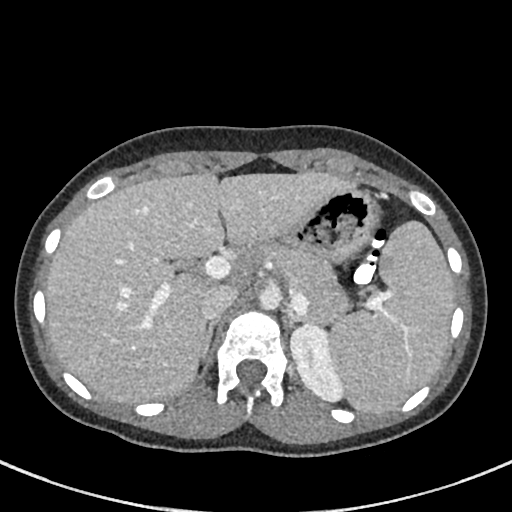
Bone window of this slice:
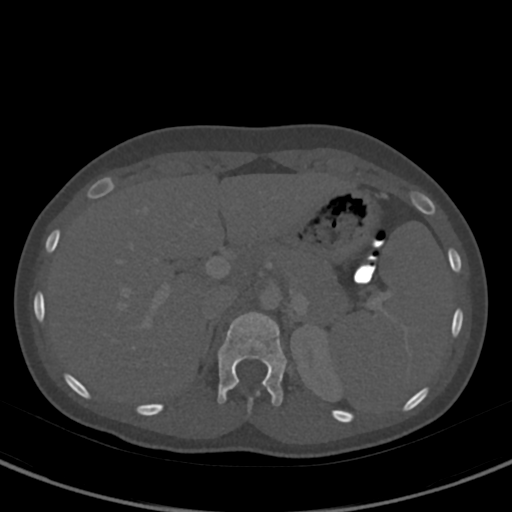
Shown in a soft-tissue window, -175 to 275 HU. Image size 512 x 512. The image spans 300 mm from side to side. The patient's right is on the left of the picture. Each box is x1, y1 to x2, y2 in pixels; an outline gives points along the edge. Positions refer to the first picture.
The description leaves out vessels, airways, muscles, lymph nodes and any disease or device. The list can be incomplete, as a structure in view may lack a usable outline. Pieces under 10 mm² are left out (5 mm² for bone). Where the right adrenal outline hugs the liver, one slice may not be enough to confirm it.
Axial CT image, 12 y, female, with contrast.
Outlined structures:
Liver: outline [300, 172, 321, 172, 354, 186, 327, 196, 282, 233, 259, 241, 221, 247, 202, 260, 201, 270, 206, 276, 235, 286, 239, 293, 219, 314, 207, 321, 196, 371, 181, 392, 149, 401, 110, 400, 94, 392, 60, 364, 52, 348, 48, 326, 46, 277, 66, 230, 85, 208, 121, 188, 149, 180, 212, 173, 220, 182, 239, 175]
Right adrenal: outline [217, 319, 219, 321, 213, 330, 208, 350, 204, 362, 202, 364, 201, 350, 208, 325, 211, 321]
Vertebral canal: outline [245, 359, 256, 359, 265, 365, 265, 375, 259, 382, 247, 384, 238, 377, 236, 372, 237, 366, 242, 360]
Pancreas: outline [266, 242, 291, 246, 327, 260, 347, 296, 349, 303, 347, 309, 328, 325, 309, 320, 306, 314, 309, 307, 307, 299, 281, 278, 270, 261, 253, 260, 242, 250, 245, 246]
Stomach: outline [350, 190, 360, 190, 369, 195, 378, 203, 381, 211, 379, 225, 372, 238, 353, 258, 336, 264, 307, 249, 279, 239, 299, 225, 329, 197]
Left adrenal: x1=283 y1=300 x2=304 y2=329
Left kidney: outline [305, 323, 318, 325, 327, 335, 330, 358, 343, 386, 343, 394, 337, 401, 329, 401, 319, 397, 305, 386, 300, 377, 290, 350, 290, 339, 293, 332]
Spleen: outline [409, 220, 421, 222, 429, 230, 443, 253, 455, 286, 456, 303, 450, 322, 448, 348, 430, 380, 400, 406, 382, 412, 364, 412, 353, 407, 346, 398, 344, 382, 332, 358, 329, 333, 339, 318, 360, 309, 377, 311, 394, 293, 380, 275, 379, 258, 390, 233]
Large bowel: outline [380, 226, 384, 226, 388, 232, 387, 237, 378, 255, 375, 273, 371, 282, 368, 285, 359, 287, 354, 284, 352, 279, 354, 270, 372, 242, 376, 231]
Bone: outline [39, 291, 43, 294, 45, 308, 43, 321, 41, 322, 37, 319, 33, 307, 34, 297]; x1=45 y1=229 x2=60 y2=253; outline [65, 373, 70, 374, 80, 382, 88, 391, 90, 397, 85, 398, 74, 391, 67, 384, 64, 378]; outline [105, 177, 109, 177, 111, 179, 114, 185, 112, 190, 97, 198, 88, 197, 87, 193, 90, 187, 98, 180]; outline [146, 403, 160, 403, 163, 405, 163, 408, 161, 411, 151, 416, 146, 416, 138, 413, 136, 411, 136, 408, 139, 405]; outline [249, 312, 268, 316, 279, 329, 280, 345, 287, 361, 279, 384, 282, 391, 279, 405, 272, 403, 270, 393, 261, 383, 267, 373, 267, 366, 258, 358, 247, 357, 235, 367, 239, 381, 226, 392, 225, 401, 218, 402, 220, 382, 218, 350, 226, 338, 232, 321]; x1=248 y1=397 x2=252 y2=412; x1=331 y1=409 x2=353 y2=422; outline [424, 387, 428, 388, 426, 396, 416, 406, 410, 410, 404, 411, 402, 409, 404, 404, 415, 393]; outline [412, 192, 418, 192, 426, 196, 433, 203, 435, 211, 432, 214, 425, 214, 420, 211, 412, 203, 410, 197, 410, 194]; x1=447 y1=248 x2=461 y2=272; x1=451 y1=308 x2=463 y2=337
Body surface (skin): outline [294, 124, 349, 128, 383, 142, 425, 172, 448, 196, 469, 227, 483, 265, 487, 316, 475, 366, 451, 405, 426, 425, 393, 441, 321, 457, 282, 457, 250, 451, 189, 453, 145, 447, 88, 427, 53, 405, 28, 368, 14, 314, 16, 275, 22, 251, 34, 223, 52, 199, 94, 159, 148, 132, 179, 126, 260, 128]